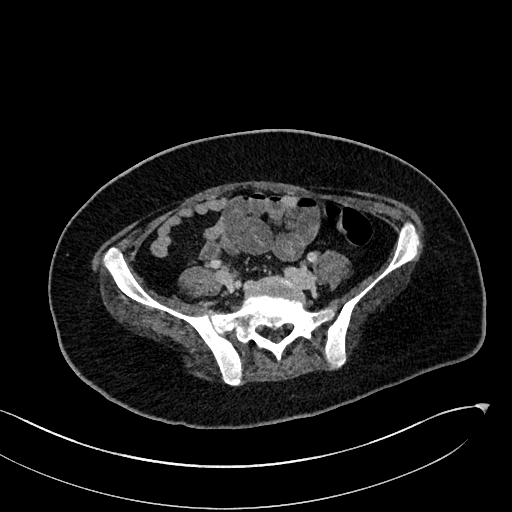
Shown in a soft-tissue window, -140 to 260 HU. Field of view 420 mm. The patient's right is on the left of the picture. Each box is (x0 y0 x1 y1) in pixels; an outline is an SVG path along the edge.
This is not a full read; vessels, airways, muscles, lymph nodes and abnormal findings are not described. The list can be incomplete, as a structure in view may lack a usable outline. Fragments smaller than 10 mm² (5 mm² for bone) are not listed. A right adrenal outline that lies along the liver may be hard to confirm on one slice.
Pediatric CT, axial slice, 15 y, boy, contrast given.
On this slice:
Small intestine: outline M253 192L301 195L316 200L320 228L297 260H282L271 251L258 254L241 251L233 259L223 251L218 258L201 260L198 255L204 241L202 231L220 218V213L213 209L172 226L169 233L171 243L163 257L150 250L157 228L180 209L206 200Z
Large intestine: (323 201 373 246)
Skeleton: outline M111 248L121 254L134 279L153 300L186 316L206 315L211 322L213 315L237 312L248 298L258 296L300 302L302 308L310 313L329 308L333 315L317 325L308 338L302 335L294 338L284 347L279 359L253 339L245 342L238 339L235 327L219 333L231 344L240 361L239 382L231 384L225 381L210 347L189 322L139 302L119 288L104 259Z with a hole M285 322L292 323L294 328L276 344L254 331L261 323L278 326Z; outline M407 225L413 227L417 237L414 256L378 279L354 304L345 331L343 354L345 359L340 365L333 366L328 361L326 353L329 328L338 318L344 305L375 281L390 265L396 253L400 233Z
Outer skin contour: outline M269 128L328 134L378 148L409 163L444 192L459 213L479 261L487 323L480 347L462 361L427 371L317 415L244 429H198L174 425L145 417L107 399L73 371L58 343L48 297V277L64 228L99 188L150 156L202 138Z